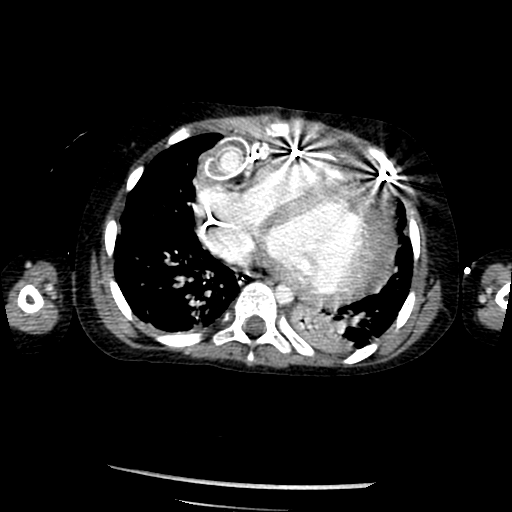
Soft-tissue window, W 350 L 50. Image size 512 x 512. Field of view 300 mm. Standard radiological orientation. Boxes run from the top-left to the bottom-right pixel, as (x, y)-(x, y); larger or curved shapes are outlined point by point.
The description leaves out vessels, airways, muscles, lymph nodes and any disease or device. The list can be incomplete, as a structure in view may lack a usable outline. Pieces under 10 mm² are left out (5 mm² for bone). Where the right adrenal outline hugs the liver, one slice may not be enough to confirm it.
Transverse CT slice, 6-year-old female, with intravenous and oral contrast.
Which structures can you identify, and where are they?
Spinal canal at (244, 315)-(265, 334). Right lung: outline (210, 132) (218, 134) (219, 138) (197, 163) (191, 202) (194, 230) (203, 248) (233, 272) (239, 289) (228, 307) (212, 323) (196, 324) (182, 331) (167, 331) (140, 319) (116, 281) (114, 249) (120, 217) (129, 192) (157, 153) (191, 136); 52.6 cm². The left lung is at outline (399, 206) (404, 211) (405, 232) (411, 244) (413, 258) (409, 290) (388, 328) (366, 344) (358, 346) (346, 335) (347, 329) (357, 322) (357, 317) (349, 306) (379, 291) (394, 272) (398, 247) (397, 209); 11.7 cm². Heart at outline (306, 155) (358, 159) (381, 183) (394, 211) (397, 254) (391, 273) (370, 292) (343, 303) (317, 303) (261, 267) (229, 263) (209, 251) (196, 233) (194, 208) (195, 195) (199, 191) (276, 162); 76.8 cm². Esophagus: (235, 270)-(257, 285). Bones at (17, 285)-(43, 312); (105, 221)-(116, 254); outline (111, 281) (113, 281) (117, 285) (129, 307) (131, 316) (130, 319) (127, 318) (118, 307) (111, 292); (127, 167)-(142, 189); (158, 335)-(199, 346); (169, 128)-(188, 143); outline (255, 283) (265, 285) (274, 296) (276, 312) (274, 326) (288, 344) (289, 350) (286, 352) (279, 350) (272, 343) (259, 343) (257, 341) (267, 330) (265, 320) (257, 314) (246, 317) (241, 325) (241, 329) (247, 336) (249, 342) (231, 339) (226, 343) (216, 344) (214, 341) (214, 337) (219, 332) (229, 328) (236, 319) (235, 306) (244, 289); (266, 123)-(287, 136); outline (282, 317) (285, 319) (288, 325) (309, 345) (313, 351) (311, 355) (300, 353) (282, 331) (280, 327) (280, 320); outline (372, 344) (375, 344) (376, 348) (368, 356) (353, 363) (347, 363) (345, 361) (357, 350); (370, 149)-(397, 175); outline (411, 293) (413, 293) (414, 295) (414, 303) (412, 310) (405, 322) (398, 327) (397, 318) (399, 312) (406, 299); (409, 219)-(419, 257); (495, 283)-(509, 308). The skin surface is at outline (180, 102) (221, 102) (244, 107) (281, 106) (334, 112) (374, 118) (404, 130) (425, 151) (443, 187) (457, 235) (459, 272) (490, 252) (504, 248) (511, 251) (510, 304) (497, 334) (489, 341) (477, 339) (458, 318) (418, 357) (390, 369) (345, 377) (244, 373) (204, 364) (126, 361) (105, 353) (76, 326) (48, 349) (37, 353) (21, 349) (1, 300) (1, 269) (29, 250) (43, 248) (68, 254) (76, 243) (90, 193) (114, 147) (141, 118).